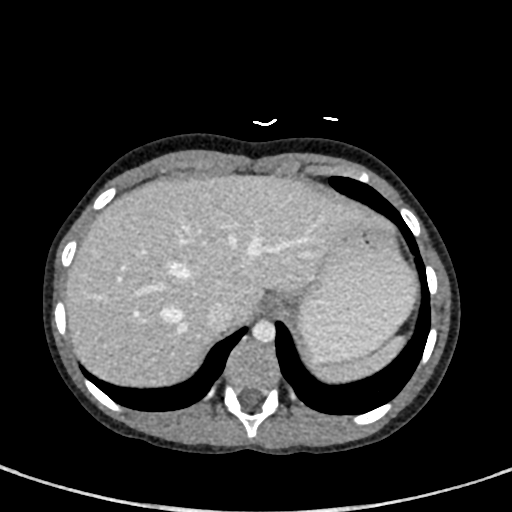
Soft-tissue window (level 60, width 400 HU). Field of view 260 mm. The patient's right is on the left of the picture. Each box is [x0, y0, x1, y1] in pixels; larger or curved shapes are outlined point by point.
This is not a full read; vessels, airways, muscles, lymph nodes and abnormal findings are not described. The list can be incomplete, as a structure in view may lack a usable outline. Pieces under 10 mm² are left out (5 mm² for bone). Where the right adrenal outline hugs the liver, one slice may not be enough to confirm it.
Pediatric CT, axial slice, 6 y, female, with contrast.
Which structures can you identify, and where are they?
| Label | Position |
|---|---|
| Spinal canal | [237, 386, 264, 412] |
| Right lung | outline 242,329 243,334 227,355 220,374 202,397 185,407 159,411 128,407 115,401 89,377 92,376 120,388 138,390 176,386 196,374 216,344; about 8.3 cm² on this slice |
| Left lung | outline 417,257 424,273 429,327 421,355 401,388 384,403 359,413 329,413 312,407 301,399 280,366 276,351 277,325 281,323 284,326 299,364 316,382 335,388 371,378 387,368 404,351 416,333 424,296; outline 335,177 348,178 356,182 360,182 373,189 391,205 408,228 416,246 417,254 411,249 410,244 402,230 395,222 387,215 367,203 339,191 331,182 332,179; about 17.0 cm² on this slice |
| Esophagus | [256, 292, 281, 317]; about 1.3 cm² on this slice |
| Liver | outline 226,176 286,178 324,188 384,218 395,227 396,233 394,235 385,229 345,231 324,254 306,284 291,297 267,290 248,317 216,337 190,374 181,380 156,386 131,386 97,376 80,362 74,352 65,309 68,274 89,224 103,208 150,182; about 107.8 cm² on this slice |
| Spleen | outline 397,336 402,336 405,339 396,354 387,363 366,375 346,381 329,381 322,378 315,372 317,368 346,364 373,354; about 3.9 cm² on this slice |
| Stomach | outline 376,230 385,231 398,242 413,268 417,288 415,304 388,341 375,351 351,361 311,365 304,357 293,322 296,300 337,240 347,232; about 31.5 cm² on this slice |
| Skeleton | [55, 303, 65, 333]; [62, 242, 75, 266]; outline 86,381 93,384 105,394 118,407 118,409 113,410 98,400 88,389; [94, 188, 114, 209]; outline 228,387 233,390 240,406 240,411 249,416 261,413 263,410 262,406 267,399 269,393 273,390 276,391 277,406 270,414 259,423 256,428 255,435 251,437 248,436 248,433 242,421 234,413 230,411 226,405 225,398 226,389; [354, 404, 390, 424]; [401, 209, 419, 235]; [423, 329, 436, 361]; [426, 266, 437, 293] |
| Outer skin contour | outline 187,133 210,133 246,140 317,137 351,144 390,168 426,212 445,245 457,280 459,331 453,354 436,390 424,406 395,432 370,445 330,455 275,455 253,451 214,456 182,455 106,427 86,410 67,386 52,359 44,330 44,271 52,242 73,208 112,163 143,144 |